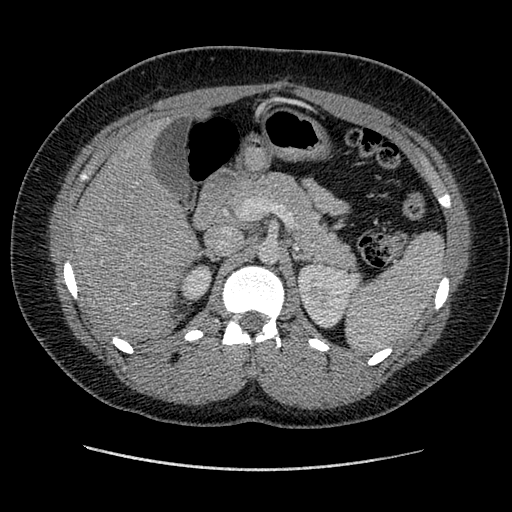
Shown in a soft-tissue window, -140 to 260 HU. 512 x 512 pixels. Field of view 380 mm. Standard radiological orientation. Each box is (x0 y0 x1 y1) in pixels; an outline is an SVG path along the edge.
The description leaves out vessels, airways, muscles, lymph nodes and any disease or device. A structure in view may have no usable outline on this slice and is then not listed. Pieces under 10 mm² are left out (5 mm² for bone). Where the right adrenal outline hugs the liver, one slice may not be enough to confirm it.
CT, axial slice, 14 y, female, with intravenous and oral contrast.
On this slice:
Spinal canal: (240 311 263 330). The liver is at outline M195 111L200 113L197 118L179 116L159 132L150 147L149 165L161 186L183 209L197 250L173 291L171 328L151 340L130 341L112 330L93 311L82 291L71 252L72 214L85 190L124 137L155 120Z; 99.4 cm². The gallbladder is at (153 118 188 198); 11.4 cm². Spleen: outline M425 232H435L442 237L444 254L435 287L422 314L411 327L389 343L371 350H353L346 340L344 326L354 297L361 288L395 264L412 240Z; 37.0 cm². Stomach: outline M281 108L292 109L317 122L331 139L332 144L329 152L320 157L303 161H289L275 155L262 139L261 126L267 114Z; 15.8 cm². Pancreas: outline M280 172L287 174L302 188L323 223L353 253L356 259L353 270L314 262L308 258L294 236L291 213L266 197L246 196L235 207L233 217L227 224H215L233 189L250 178Z; 25.0 cm². The duodenum is at outline M252 132L259 135L267 149L268 167L238 183L226 196L211 224L201 230L195 229L192 225V213L202 186L233 159L245 138Z; 15.7 cm². Small intestine: outline M304 178H308L321 184L331 193L341 199L348 208L346 214L340 217L326 215L319 208L304 186Z; 5.0 cm². Large intestine: outline M211 116H218L230 122L239 133V144L229 162L201 182L195 183L190 177L187 165L188 133L194 122Z; outline M362 126L373 130L397 146L401 152V159L397 167L393 169L383 167L378 164L372 156H364L356 150L349 139V133L351 129Z; (358 227 406 267); (402 193 423 218); 32.6 cm². Right kidney at (180 266 210 300); 4.5 cm². Left kidney at outline M307 265L333 266L354 273L360 280L361 284L350 300L344 314L330 328H323L314 321L300 297L299 272L302 267Z; 15.8 cm². Bones: outline M66 263H68L71 266V269L74 274V279L77 287L75 297L72 295L64 281L63 272L64 265Z; outline M115 337L126 341L131 346L133 351L131 353H128L118 348L113 343V339Z; (185 329 202 340); (222 322 250 345); outline M250 266L263 268L271 272L280 281L283 289L280 312L275 318L277 333L259 342L255 339L260 333L262 335L264 333L262 328L271 318L255 309H248L243 312L229 311L223 300L224 285L228 278L242 268Z; (276 337 281 347); (309 338 328 351); outline M386 348H389L391 350L386 357L375 364L370 365L368 363V360L375 353Z; (435 278 448 308); (439 194 449 206). Skin surface at outline M199 46L324 50L376 60L409 74L431 89L456 114L479 147L495 180L510 225V277L501 307L484 339L464 360L389 413L356 425L309 431L257 422L217 427L164 423L118 409L88 393L55 363L26 323L12 282L10 236L16 199L38 149L74 105L111 77L147 58Z.